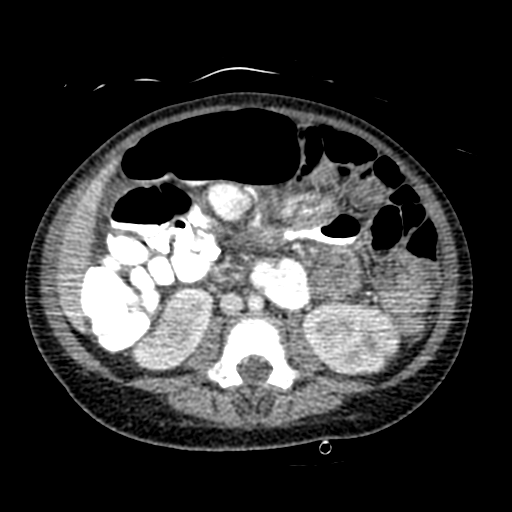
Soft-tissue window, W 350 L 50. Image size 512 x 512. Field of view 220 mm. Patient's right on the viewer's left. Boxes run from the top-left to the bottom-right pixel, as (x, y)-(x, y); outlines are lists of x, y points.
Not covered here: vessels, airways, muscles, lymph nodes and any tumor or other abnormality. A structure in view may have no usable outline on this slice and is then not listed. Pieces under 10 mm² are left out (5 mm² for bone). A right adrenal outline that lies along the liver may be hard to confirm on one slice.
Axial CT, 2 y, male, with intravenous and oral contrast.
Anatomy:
- Liver: outline (118, 155) (121, 156) (119, 164) (99, 203) (81, 279) (79, 301) (84, 327) (81, 332) (64, 313) (58, 296) (56, 270) (59, 249) (66, 226) (85, 191) (99, 172); area 7.2 cm²
- Large bowel: outline (244, 106) (275, 110) (295, 122) (300, 144) (298, 171) (277, 185) (243, 183) (241, 187) (249, 194) (252, 203) (245, 216) (236, 223) (215, 217) (202, 189) (198, 185) (194, 187) (191, 191) (193, 203) (187, 213) (176, 216) (169, 226) (143, 241) (147, 247) (161, 254) (195, 251) (209, 262) (208, 271) (191, 283) (157, 286) (161, 294) (159, 305) (145, 333) (124, 349) (104, 349) (94, 338) (91, 317) (82, 310) (82, 285) (100, 205) (120, 167) (124, 152) (145, 133) (162, 124) (195, 114); outline (264, 254) (287, 256) (301, 264) (310, 290) (310, 299) (305, 307) (290, 309) (280, 306) (264, 297) (251, 284) (249, 275) (252, 267) (256, 260); area 53.8 cm²
- Right kidney: outline (185, 287) (203, 289) (211, 296) (210, 315) (201, 339) (189, 355) (174, 367) (150, 370) (139, 366) (134, 360) (132, 349) (150, 332) (169, 297); area 7.6 cm²
- Small bowel: outline (307, 121) (324, 122) (355, 132) (383, 149) (402, 168) (437, 226) (442, 248) (441, 289) (431, 324) (424, 336) (414, 343) (403, 339) (396, 322) (382, 307) (377, 293) (368, 283) (348, 299) (340, 301) (325, 301) (312, 293) (310, 274) (320, 250) (320, 242) (316, 238) (295, 239) (268, 251) (221, 248) (213, 259) (191, 249) (158, 251) (146, 241) (169, 228) (177, 218) (186, 217) (196, 202) (202, 213) (219, 224) (233, 228) (246, 225) (252, 215) (254, 197) (245, 186) (275, 188) (295, 178) (303, 164) (299, 126); area 50.5 cm²
- Left kidney: outline (327, 303) (367, 306) (383, 312) (392, 320) (397, 330) (399, 346) (384, 368) (373, 373) (343, 374) (332, 370) (321, 360) (306, 337) (302, 320) (312, 309); area 10.1 cm²
- Bone: outline (248, 319) (264, 320) (277, 331) (278, 342) (282, 347) (285, 362) (295, 373) (288, 387) (282, 388) (268, 383) (273, 367) (262, 355) (254, 353) (243, 357) (236, 364) (236, 371) (241, 378) (241, 383) (223, 387) (209, 376) (209, 370) (221, 360) (232, 329) (242, 320)
- Body surface (skin): outline (227, 94) (303, 98) (361, 120) (414, 159) (439, 186) (457, 216) (469, 251) (473, 284) (471, 310) (461, 347) (451, 368) (432, 394) (407, 416) (380, 431) (327, 443) (246, 452) (199, 452) (151, 445) (119, 434) (85, 412) (52, 373) (34, 341) (25, 305) (26, 266) (38, 224) (62, 184) (91, 153) (134, 122) (171, 106)